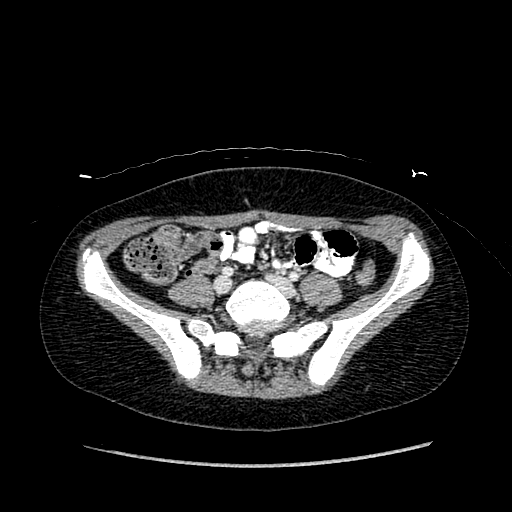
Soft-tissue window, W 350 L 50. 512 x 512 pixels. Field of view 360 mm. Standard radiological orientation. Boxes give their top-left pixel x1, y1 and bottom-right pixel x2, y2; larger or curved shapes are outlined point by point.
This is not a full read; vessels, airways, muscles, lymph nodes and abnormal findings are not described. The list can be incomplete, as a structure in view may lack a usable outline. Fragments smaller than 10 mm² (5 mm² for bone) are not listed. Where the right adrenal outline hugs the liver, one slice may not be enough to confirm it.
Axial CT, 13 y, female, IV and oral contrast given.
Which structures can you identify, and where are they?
Small bowel: outline [263, 220, 308, 230, 341, 228, 351, 232, 359, 247, 353, 267, 338, 277, 312, 265, 298, 268, 274, 267, 270, 262, 272, 248, 281, 261, 288, 261, 293, 256, 294, 235, 279, 231, 258, 235, 253, 253, 254, 262, 251, 264, 233, 259, 220, 259, 224, 248, 219, 233, 221, 231, 228, 230, 235, 235, 241, 227, 252, 227]
Large bowel: outline [165, 224, 175, 225, 187, 233, 203, 230, 215, 232, 222, 244, 217, 265, 200, 273, 184, 274, 197, 260, 208, 255, 208, 252, 202, 249, 182, 261, 177, 267, 176, 278, 168, 283, 152, 285, 147, 283, 140, 273, 130, 271, 123, 261, 126, 245, 132, 239, 146, 236]; outline [367, 259, 372, 260, 375, 264, 375, 276, 373, 281, 369, 285, 363, 287, 356, 283, 355, 274, 358, 270, 362, 268, 363, 262]
Bone: outline [87, 249, 89, 249, 89, 257, 94, 252, 99, 254, 110, 279, 128, 299, 147, 310, 179, 320, 182, 331, 195, 343, 199, 351, 201, 365, 194, 377, 187, 378, 179, 372, 167, 344, 151, 326, 125, 308, 117, 306, 111, 300, 86, 289, 84, 267, 87, 261, 82, 256]; outline [192, 320, 199, 320, 207, 323, 214, 334, 224, 331, 235, 334, 240, 341, 239, 343, 236, 343, 238, 349, 237, 354, 233, 356, 218, 354, 216, 353, 215, 344, 213, 342, 206, 346, 204, 345, 203, 342, 194, 335, 197, 332, 190, 330, 188, 327]; outline [251, 281, 262, 281, 279, 290, 289, 305, 288, 312, 283, 319, 277, 320, 272, 318, 262, 320, 260, 318, 252, 318, 240, 324, 231, 317, 226, 309, 226, 303, 238, 288]; outline [314, 322, 324, 323, 326, 329, 302, 353, 298, 353, 290, 357, 281, 357, 274, 354, 274, 348, 272, 346, 271, 341, 275, 336, 288, 331, 296, 332, 305, 325]; outline [410, 233, 413, 234, 413, 238, 429, 260, 427, 278, 393, 301, 353, 337, 334, 372, 323, 384, 313, 382, 308, 373, 310, 364, 314, 354, 331, 333, 332, 322, 363, 313, 386, 294, 397, 275, 402, 246, 410, 237]
Body surface (skin): outline [240, 165, 289, 166, 342, 174, 404, 196, 429, 215, 455, 258, 469, 308, 467, 334, 459, 358, 436, 389, 400, 407, 332, 425, 283, 431, 228, 431, 142, 415, 75, 386, 59, 373, 44, 347, 38, 314, 46, 275, 71, 230, 84, 217, 112, 202, 205, 170]